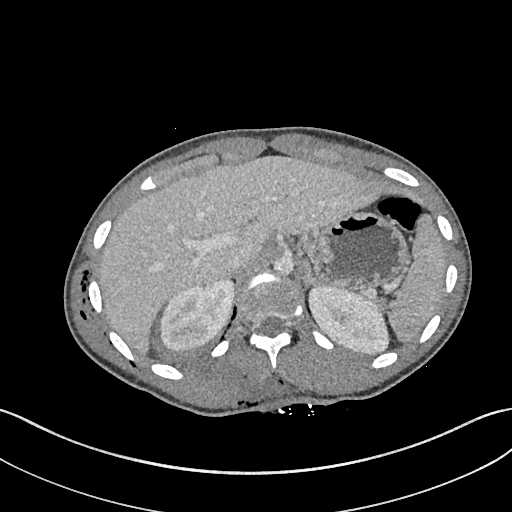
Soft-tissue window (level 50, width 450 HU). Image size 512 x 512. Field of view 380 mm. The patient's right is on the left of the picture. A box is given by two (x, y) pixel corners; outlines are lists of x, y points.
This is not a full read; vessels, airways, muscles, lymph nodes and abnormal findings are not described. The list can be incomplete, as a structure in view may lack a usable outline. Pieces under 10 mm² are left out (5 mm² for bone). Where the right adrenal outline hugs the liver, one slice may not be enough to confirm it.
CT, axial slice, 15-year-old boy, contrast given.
On this slice:
Liver: outline (267, 156) (310, 162) (400, 186) (413, 192) (423, 203) (406, 194) (385, 193) (364, 206) (309, 229) (277, 235) (235, 271) (186, 285) (171, 293) (151, 319) (145, 350) (135, 349) (110, 321) (102, 292) (102, 256) (118, 217) (139, 199) (177, 180) (219, 166); 138.9 cm². Right kidney: outline (224, 279) (232, 281) (234, 294) (228, 316) (219, 331) (206, 343) (194, 349) (176, 352) (166, 348) (160, 336) (160, 321) (168, 301) (187, 288) (206, 286); 21.4 cm². Spinal canal: (260, 315)-(282, 335). The stomach is at outline (359, 212) (375, 213) (388, 220) (403, 235) (407, 246) (406, 260) (396, 277) (385, 285) (370, 289) (342, 287) (319, 277) (300, 240) (305, 232); 34.6 cm². Left kidney: outline (316, 285) (347, 290) (374, 304) (386, 325) (387, 347) (379, 353) (365, 354) (347, 349) (333, 340) (318, 325) (310, 309) (308, 296) (310, 290); 21.3 cm². Large intestine: (374, 195)-(426, 234); 7.1 cm². Pancreas at (376, 296)-(388, 312). Spleen: outline (425, 215) (430, 216) (439, 237) (444, 263) (443, 275) (427, 321) (410, 339) (402, 341) (397, 337) (392, 326) (390, 313) (410, 270) (416, 231) (420, 220); 21.4 cm². The bones are at (88, 282)-(101, 311); outline (106, 221) (109, 221) (111, 224) (110, 229) (103, 243) (98, 248) (96, 248) (93, 242) (94, 235) (98, 227); outline (111, 332) (117, 334) (126, 344) (131, 352) (133, 359) (127, 358) (116, 348) (110, 339) (109, 335); (141, 177)-(155, 189); (151, 364)-(181, 379); (211, 341)-(228, 356); outline (263, 273) (271, 274) (276, 279) (268, 282) (262, 282) (250, 287) (249, 286) (252, 279) (257, 275); outline (284, 332) (289, 335) (290, 340) (277, 351) (275, 357) (276, 363) (274, 367) (272, 365) (270, 356) (267, 351) (260, 347) (257, 347) (254, 343) (251, 342) (250, 339) (254, 334) (274, 338) (277, 335); (295, 306)-(302, 315); outline (315, 331) (319, 332) (324, 336) (332, 344) (332, 347) (328, 349) (319, 345) (315, 340) (313, 334) (313, 332); (372, 352)-(396, 368); outline (387, 168) (394, 168) (407, 172) (415, 178) (418, 184) (415, 186) (408, 185) (390, 177) (384, 171); outline (436, 315) (439, 316) (439, 323) (437, 327) (427, 339) (421, 342) (420, 338) (423, 331) (430, 320); (437, 216)-(452, 239); (445, 265)-(457, 291). Skin surface: outline (290, 126) (333, 130) (382, 146) (418, 167) (443, 193) (461, 225) (471, 262) (467, 302) (444, 344) (411, 374) (371, 397) (341, 405) (294, 405) (282, 411) (246, 411) (219, 416) (201, 415) (167, 403) (126, 383) (96, 363) (80, 347) (70, 330) (64, 307) (64, 287) (80, 237) (106, 195) (143, 161) (186, 140) (224, 130).